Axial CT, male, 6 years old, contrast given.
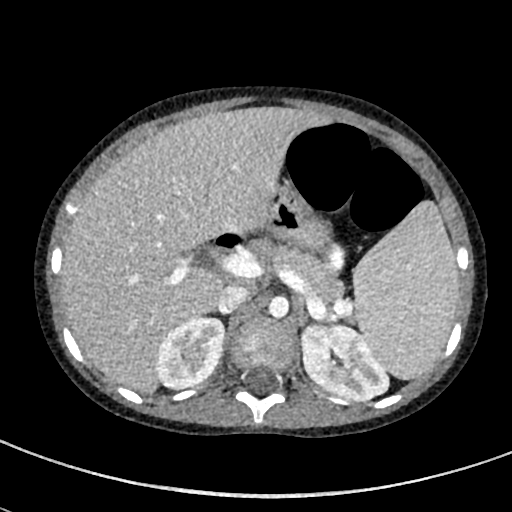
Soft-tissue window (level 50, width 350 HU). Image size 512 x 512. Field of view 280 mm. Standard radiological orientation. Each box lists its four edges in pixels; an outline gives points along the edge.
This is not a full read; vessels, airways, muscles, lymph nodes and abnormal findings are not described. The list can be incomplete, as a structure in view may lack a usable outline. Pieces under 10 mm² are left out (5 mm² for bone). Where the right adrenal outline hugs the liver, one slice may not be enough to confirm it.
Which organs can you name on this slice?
Vertebral canal, liver, gallbladder, spleen, stomach, pancreas, small bowel, large bowel, right kidney and left kidney.
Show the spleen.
Outline (423, 200) (432, 201) (441, 217) (455, 263) (458, 298) (451, 328) (438, 359) (420, 374) (402, 379) (383, 367) (360, 330) (354, 308) (352, 275) (366, 252).
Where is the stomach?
At left=214, top=231, right=246, bottom=251; outline (280, 185) (285, 186) (308, 211) (326, 219) (331, 224) (334, 235) (324, 250) (315, 252) (281, 241) (272, 234) (268, 219) (274, 193).
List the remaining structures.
Vertebral canal: left=246, top=367, right=274, bottom=394
Liver: outline (260, 107) (312, 110) (333, 120) (306, 125) (285, 144) (265, 225) (261, 230) (224, 229) (198, 244) (191, 253) (189, 263) (192, 267) (208, 269) (215, 262) (230, 274) (253, 279) (256, 290) (230, 312) (198, 313) (173, 326) (157, 348) (156, 389) (147, 394) (134, 391) (106, 376) (90, 360) (70, 325) (64, 297) (63, 264) (74, 220) (98, 180) (150, 138) (196, 118)
Gallbladder: left=192, top=246, right=211, bottom=267
Pancreas: outline (261, 237) (272, 238) (279, 242) (302, 248) (322, 259) (333, 269) (335, 276) (343, 284) (341, 297) (334, 302) (323, 299) (289, 265) (284, 265) (277, 270) (264, 269) (247, 245) (251, 240)
Small bowel: outline (334, 240) (336, 240) (341, 245) (345, 253) (344, 264) (338, 275) (332, 265) (321, 256) (321, 254) (328, 249)
Large bowel: outline (333, 122) (344, 122) (363, 130) (367, 134) (370, 151) (377, 146) (391, 150) (421, 181) (422, 197) (389, 229) (369, 231) (358, 227) (349, 212) (351, 196) (335, 211) (315, 209) (292, 182) (285, 155) (290, 139) (308, 126)
Right kidney: outline (193, 318) (219, 320) (224, 328) (223, 348) (216, 365) (204, 380) (182, 390) (174, 390) (165, 386) (159, 379) (158, 351) (162, 341) (173, 328)
Left kidney: outline (312, 322) (321, 322) (328, 326) (339, 324) (353, 329) (386, 373) (386, 390) (371, 399) (355, 401) (335, 395) (314, 381) (305, 369) (301, 344) (302, 332)
Bone: left=51, top=249, right=61, bottom=272; left=64, top=329, right=82, bottom=360; left=118, top=388, right=141, bottom=403; left=174, top=390, right=194, bottom=399; outline (244, 391) (258, 401) (263, 400) (275, 393) (283, 396) (284, 400) (282, 402) (278, 402) (270, 406) (261, 416) (261, 421) (257, 422) (255, 421) (254, 414) (251, 408) (243, 401) (236, 398) (236, 395) (239, 392); left=375, top=395, right=400, bottom=407; left=446, top=324, right=460, bottom=355; left=457, top=248, right=467, bottom=268
Body surface (skin): outline (248, 85) (330, 90) (383, 108) (411, 127) (438, 154) (473, 208) (485, 244) (487, 266) (487, 299) (479, 336) (466, 363) (450, 384) (428, 404) (402, 419) (361, 433) (323, 438) (259, 433) (209, 436) (170, 433) (127, 421) (99, 406) (67, 376) (46, 342) (36, 309) (34, 258) (44, 215) (67, 175) (109, 131) (154, 102) (194, 90)